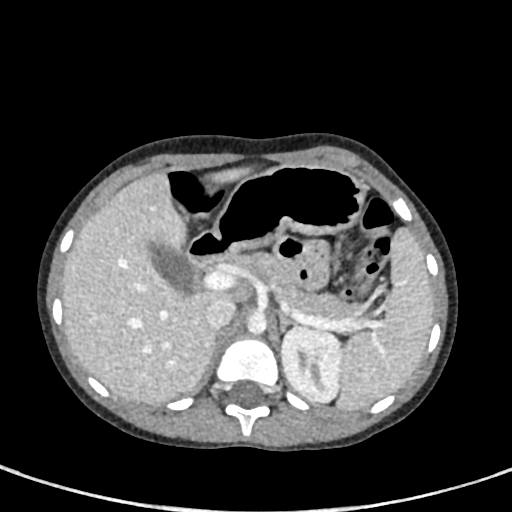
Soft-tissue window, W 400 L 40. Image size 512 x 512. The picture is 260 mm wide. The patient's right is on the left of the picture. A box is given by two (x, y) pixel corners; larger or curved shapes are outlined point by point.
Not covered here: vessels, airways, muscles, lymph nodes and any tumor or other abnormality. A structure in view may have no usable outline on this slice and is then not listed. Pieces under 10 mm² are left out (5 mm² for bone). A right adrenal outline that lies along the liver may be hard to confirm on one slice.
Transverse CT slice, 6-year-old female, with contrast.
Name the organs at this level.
Spinal canal, liver, gallbladder, spleen, stomach, pancreas, duodenum, small intestine, large intestine and left kidney.
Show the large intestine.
Outline (173, 170) (193, 171) (200, 174) (212, 185) (224, 186) (227, 190) (225, 198) (210, 216) (200, 220) (189, 217) (174, 204) (172, 199) (167, 173); outline (372, 194) (383, 197) (395, 216) (395, 220) (390, 227) (389, 259) (374, 285) (364, 297) (358, 300) (343, 298) (339, 295) (339, 292) (350, 279) (356, 258) (367, 242) (367, 237) (361, 228) (360, 218) (363, 207).
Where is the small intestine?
Outline (285, 234) (305, 238) (322, 237) (331, 243) (331, 266) (329, 281) (326, 286) (317, 291) (306, 291) (298, 287) (293, 281) (272, 251) (275, 242).
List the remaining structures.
Spinal canal: outline (241, 380) (253, 381) (258, 384) (263, 390) (263, 400) (258, 406) (247, 409) (234, 404) (230, 400) (230, 390) (237, 382)
Liver: outline (158, 172) (166, 175) (170, 201) (185, 222) (187, 231) (182, 249) (153, 237) (143, 240) (145, 256) (153, 272) (183, 295) (192, 296) (202, 289) (229, 292) (242, 286) (249, 297) (244, 301) (214, 299) (205, 306) (204, 316) (215, 334) (215, 343) (197, 385) (190, 393) (169, 402) (145, 404) (123, 397) (100, 383) (74, 355) (64, 332) (63, 279) (72, 244) (95, 213) (131, 182); outline (244, 166) (251, 166) (254, 169) (237, 181) (227, 183) (214, 183) (206, 178) (207, 174) (220, 172) (230, 168)
Gallbladder: outline (147, 239) (157, 240) (171, 246) (196, 266) (196, 287) (192, 294) (178, 291) (156, 273) (150, 264) (146, 252) (145, 241)
Spleen: outline (403, 227) (418, 242) (427, 266) (433, 309) (430, 336) (415, 371) (402, 386) (362, 407) (341, 410) (336, 402) (340, 395) (344, 346) (354, 334) (378, 330) (386, 323) (386, 309) (395, 287) (391, 280) (391, 241) (396, 230)
Stomach: outline (290, 164) (330, 166) (353, 175) (362, 191) (357, 222) (346, 229) (323, 233) (286, 228) (269, 244) (247, 250) (235, 249) (219, 237) (214, 223) (238, 183) (248, 176)
Pancreas: outline (260, 251) (271, 254) (300, 290) (336, 296) (351, 305) (354, 313) (346, 318) (335, 319) (299, 311) (268, 288) (249, 269) (228, 261) (236, 256)
Duodenum: outline (207, 230) (212, 230) (224, 243) (233, 249) (236, 254) (213, 265) (201, 268) (198, 267) (188, 257) (187, 248) (193, 238)
Left kidney: outline (298, 325) (312, 330) (325, 330) (334, 335) (341, 344) (342, 365) (339, 388) (335, 397) (327, 403) (311, 401) (304, 397) (289, 383) (284, 374) (281, 358) (282, 341) (287, 331)
Skeleton: (53, 299)-(62, 323); (60, 231)-(73, 251); (88, 378)-(108, 396); (168, 398)-(192, 409); outline (244, 340) (256, 340) (261, 342) (271, 351) (277, 369) (277, 377) (272, 385) (249, 378) (226, 381) (218, 376) (218, 369) (226, 350) (236, 342); outline (230, 404) (239, 406) (245, 410) (265, 406) (269, 410) (269, 412) (265, 416) (258, 416) (253, 421) (249, 434) (245, 435) (242, 431) (242, 425) (240, 420) (236, 416) (227, 413) (225, 410) (226, 407); (287, 393)-(308, 409); (371, 396)-(393, 412); (393, 198)-(411, 220); (427, 254)-(437, 274); (428, 325)-(440, 351)
Outer skin contour: outline (301, 133) (336, 134) (370, 148) (416, 194) (445, 238) (457, 282) (457, 320) (449, 355) (430, 392) (406, 417) (375, 435) (346, 447) (315, 451) (268, 451) (249, 447) (197, 449) (163, 445) (130, 435) (99, 417) (75, 395) (58, 371) (46, 345) (38, 313) (40, 261) (52, 228) (63, 210) (105, 166) (150, 142) (186, 135) (269, 138)